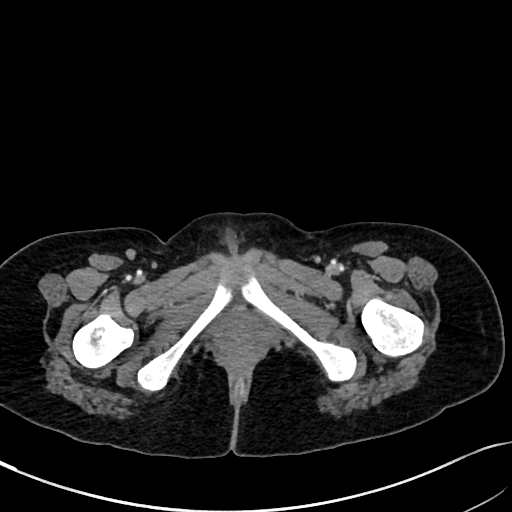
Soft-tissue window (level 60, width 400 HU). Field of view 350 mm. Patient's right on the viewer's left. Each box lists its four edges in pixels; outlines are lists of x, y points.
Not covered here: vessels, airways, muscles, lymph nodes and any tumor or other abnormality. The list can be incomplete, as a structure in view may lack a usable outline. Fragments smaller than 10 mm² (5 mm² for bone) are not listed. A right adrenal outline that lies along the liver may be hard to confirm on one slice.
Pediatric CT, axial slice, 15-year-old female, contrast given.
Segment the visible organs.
Right proximal femur: left=72, top=314, right=132, bottom=368. Left proximal femur at outline (371, 299) (381, 300) (406, 310) (420, 319) (423, 327) (423, 336) (420, 345) (416, 349) (400, 356) (391, 356) (376, 348) (361, 321) (362, 312). Other bones: outline (220, 285) (229, 292) (230, 297) (228, 301) (187, 345) (167, 377) (166, 383) (161, 388) (155, 390) (143, 387) (138, 381) (138, 372) (152, 360) (165, 353) (184, 336) (211, 303) (216, 290); outline (253, 277) (268, 299) (316, 341) (347, 348) (353, 353) (356, 359) (356, 365) (354, 372) (349, 378) (341, 380) (331, 379) (318, 356) (309, 346) (291, 330) (246, 299) (242, 288). The outer skin contour is at outline (222, 212) (275, 214) (306, 230) (324, 230) (354, 222) (397, 222) (429, 228) (450, 238) (477, 263) (495, 294) (505, 340) (503, 364) (498, 376) (480, 394) (416, 427) (331, 449) (269, 457) (228, 454) (186, 459) (147, 455) (77, 441) (34, 425) (0, 406) (0, 263) (3, 260) (26, 245) (53, 234) (131, 227) (164, 238) (196, 218).